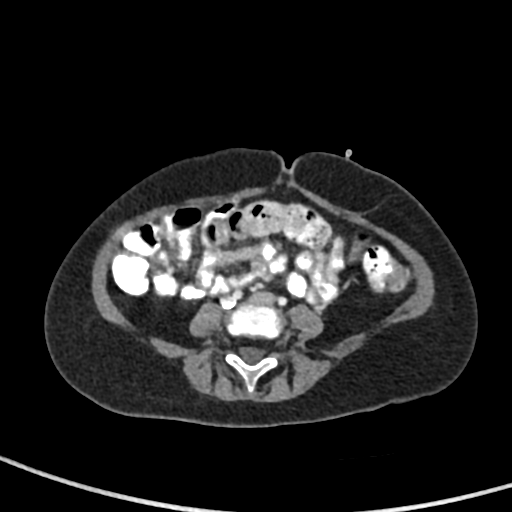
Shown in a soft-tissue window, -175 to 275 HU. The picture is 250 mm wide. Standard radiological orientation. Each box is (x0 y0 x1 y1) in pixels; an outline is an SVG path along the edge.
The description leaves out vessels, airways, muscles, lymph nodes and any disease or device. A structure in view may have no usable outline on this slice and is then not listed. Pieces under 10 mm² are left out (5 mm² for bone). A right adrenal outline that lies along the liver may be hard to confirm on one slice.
CT, axial slice, 3-year-old male, with contrast.
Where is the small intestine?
Outline M232 197L239 199V206L225 216L211 219L200 230L199 240L203 248L220 249L241 242L284 236L306 250L320 252L335 234L347 235L357 228L373 234L375 241L363 250L359 262L349 264L339 273L337 296L326 303L310 306L291 297L284 286L259 281L244 289L237 288L227 296L195 300L179 296L158 297L152 285L150 264L152 256L163 245L162 215L179 207Z.
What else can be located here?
Large intestine: outline M142 223L159 224L162 241L159 249L149 257L148 292L144 295L134 296L125 293L116 285L110 270V260L123 236L133 227Z; outline M257 200L300 203L310 207L331 227L327 243L320 250H312L286 235L273 234L219 247L203 245L201 232L210 222L223 219L234 210Z; outline M375 244H380L386 248L397 261L409 270L408 283L401 291L378 295L373 293L370 289L364 273L363 257L365 251Z
Skeleton: outline M228 354H233L237 356L249 366H254L263 359L269 357L274 358L277 363L275 366L266 370L255 380V384L252 390L250 391L246 384L245 378L234 366L227 362L226 356Z; outline M248 306H252L255 308H270L274 311L277 318L278 326V332L275 336L268 337L258 333L233 334L230 332L228 326L232 323V315L241 308Z
Outer skin contour: outline M240 147L268 150L286 157L313 152L342 154L392 179L421 203L455 248L469 276L476 301L477 331L473 350L454 381L425 397L324 421L270 427H219L116 413L88 399L63 378L48 350L44 314L54 276L78 237L117 197L152 172L189 156Z